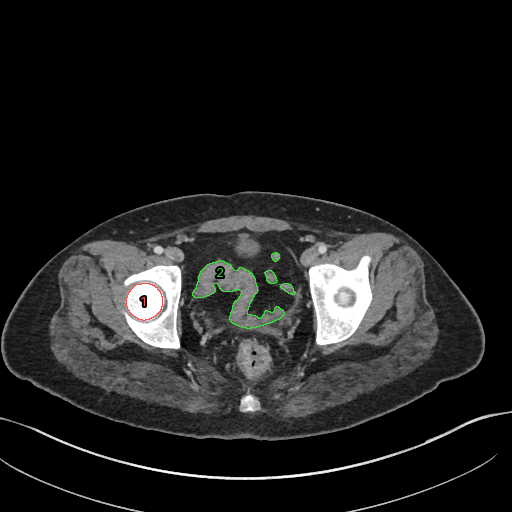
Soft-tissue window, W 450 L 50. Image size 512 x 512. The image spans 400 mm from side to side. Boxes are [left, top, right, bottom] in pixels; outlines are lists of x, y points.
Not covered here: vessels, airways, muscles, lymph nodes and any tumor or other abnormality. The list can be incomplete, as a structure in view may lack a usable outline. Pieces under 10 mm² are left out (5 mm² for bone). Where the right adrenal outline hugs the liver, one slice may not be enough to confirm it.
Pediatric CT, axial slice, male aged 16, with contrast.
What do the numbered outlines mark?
1: head of the right femur
2: large bowel
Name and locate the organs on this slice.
Large bowel: outline 219,260 230,264 234,270 242,267 254,276 258,290 249,304 248,314 259,318 265,310 272,312 276,306 282,309 284,314 272,322 246,328 232,323 229,319 232,305 240,295 240,290 223,291 214,283 215,291 213,293 203,297 194,297 192,292 196,287 200,271 207,264; [264, 270, 277, 283]; [271, 252, 279, 261]; [280, 283, 295, 294]
Bladder: [235, 239, 260, 258]
Rectum: [237, 338, 271, 379]
Head of the right femur: [126, 283, 162, 320]
Head of the left femur: [337, 292, 350, 304]
Remaining bones: outline 158,265 176,266 180,270 181,286 175,322 179,340 179,347 177,348 158,347 146,343 129,326 126,319 126,314 138,322 153,321 167,309 168,300 166,293 157,283 148,279 143,281 137,280 127,285 124,283 130,276; [240, 396, 258, 411]; outline 364,256 369,257 367,269 372,298 361,321 354,332 345,339 325,344 317,343 317,318 310,289 310,268 321,264 333,264 345,270 353,270 with a hole 342,286 356,293 356,301 350,307 343,308 333,300 333,295
Body surface (skin): outline 239,192 277,192 327,200 372,214 408,234 437,261 473,307 485,339 479,362 466,373 443,382 418,399 354,427 317,437 262,441 250,438 196,439 111,421 15,375 1,360 1,327 18,298 36,273 77,238 119,214 154,202 192,194